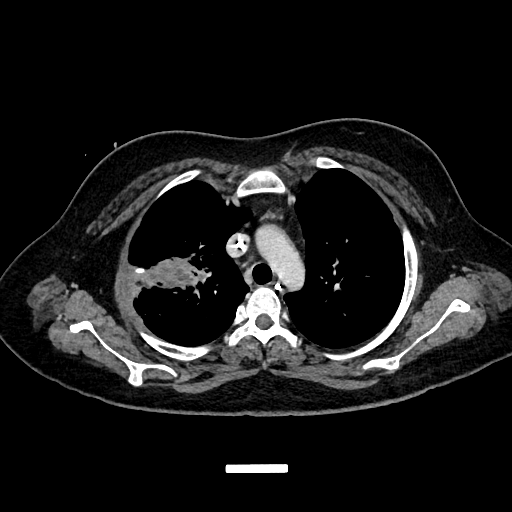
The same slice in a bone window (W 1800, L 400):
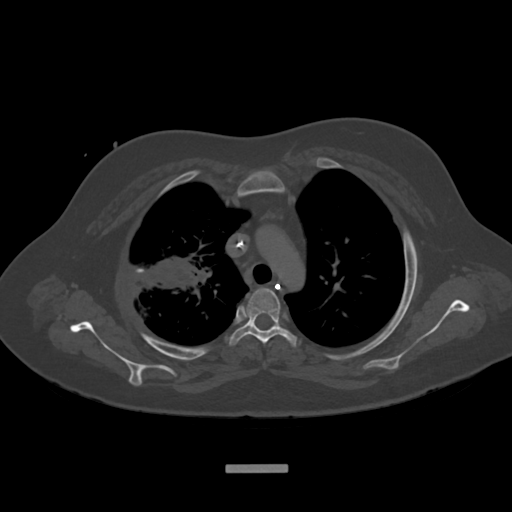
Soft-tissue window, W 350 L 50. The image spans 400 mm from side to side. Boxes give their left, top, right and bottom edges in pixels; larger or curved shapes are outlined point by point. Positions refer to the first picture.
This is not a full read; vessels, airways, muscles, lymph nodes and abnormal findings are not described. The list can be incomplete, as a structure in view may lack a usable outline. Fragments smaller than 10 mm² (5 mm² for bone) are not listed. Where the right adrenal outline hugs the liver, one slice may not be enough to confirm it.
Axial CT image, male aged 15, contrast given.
Anatomy:
Vertebral canal: left=256, top=314, right=271, bottom=329. Right lung: outline (188, 182) (202, 182) (210, 186) (227, 208) (242, 208) (251, 215) (227, 238) (224, 246) (225, 253) (248, 289) (236, 304) (235, 314) (227, 328) (210, 341) (198, 345) (182, 345) (157, 335) (145, 323) (146, 308) (139, 297) (145, 290) (158, 288) (170, 290) (173, 294) (179, 290) (189, 291) (199, 300) (200, 286) (212, 275) (209, 267) (200, 266) (205, 254) (199, 252) (206, 244) (200, 241) (195, 251) (183, 257) (170, 255) (148, 265) (130, 260) (132, 239) (146, 213) (169, 190). The left lung is at outline (333, 168) (357, 177) (385, 205) (399, 231) (404, 269) (401, 297) (387, 322) (366, 339) (340, 347) (321, 345) (308, 338) (296, 326) (284, 299) (287, 294) (299, 292) (306, 282) (306, 238) (296, 211) (296, 201) (320, 171) with a hole (336, 256) (340, 262) (333, 276) (331, 265) with a hole (342, 277) (340, 286) (343, 290) (333, 293) (333, 285). Esophagus at left=272, top=280, right=285, bottom=293. The bone is at outline (82, 321) (88, 321) (102, 341) (112, 350) (126, 359) (140, 364) (161, 364) (172, 369) (175, 375) (164, 369) (157, 367) (146, 367) (141, 372) (141, 383) (138, 385) (131, 383) (128, 380) (130, 376) (130, 369) (127, 364) (114, 353) (104, 347) (101, 342) (98, 339) (96, 339) (95, 335) (90, 330) (81, 329) (77, 332) (72, 332) (70, 330) (70, 326) (72, 324) (76, 324); outline (143, 333) (161, 342) (184, 348) (204, 348) (206, 352) (193, 359) (184, 360) (171, 357) (150, 345) (142, 336); outline (191, 171) (197, 171) (198, 173) (192, 178) (186, 181) (178, 182) (162, 193) (160, 193) (171, 181) (182, 174); outline (260, 288) (270, 289) (277, 297) (279, 301) (278, 323) (282, 328) (295, 336) (296, 341) (294, 346) (279, 334) (273, 335) (265, 343) (251, 334) (241, 337) (231, 345) (229, 343) (230, 336) (249, 319) (248, 317) (244, 317) (237, 323) (236, 312) (238, 308) (243, 306) (245, 309) (248, 306) (251, 296) with a hole (262, 313) (266, 314) (271, 320) (270, 325) (264, 330) (259, 329) (255, 325) (255, 318); left=237, top=171, right=284, bottom=195; left=317, top=158, right=341, bottom=167; outline (405, 231) (409, 234) (415, 248) (417, 258) (417, 274) (413, 295) (403, 317) (392, 332) (384, 340) (371, 349) (363, 353) (341, 359) (334, 359) (329, 357) (327, 355) (345, 356) (366, 346) (385, 330) (394, 317) (402, 300) (406, 282) (406, 260) (404, 253); outline (455, 299) (460, 299) (465, 302) (470, 308) (466, 312) (450, 312) (441, 321) (434, 331) (417, 341) (414, 347) (411, 347) (400, 357) (396, 368) (388, 369) (386, 367) (380, 367) (375, 365) (366, 368) (364, 367) (371, 360) (391, 358) (400, 354) (404, 348) (408, 347) (408, 343) (411, 339) (416, 340) (429, 331) (439, 321) (450, 304). Body surface (skin): outline (338, 118) (384, 122) (419, 138) (441, 161) (472, 216) (511, 243) (510, 357) (416, 397) (369, 409) (282, 417) (180, 415) (119, 407) (67, 389) (33, 370) (1, 342) (1, 272) (56, 222) (88, 174) (115, 147) (146, 134) (170, 130) (253, 138).